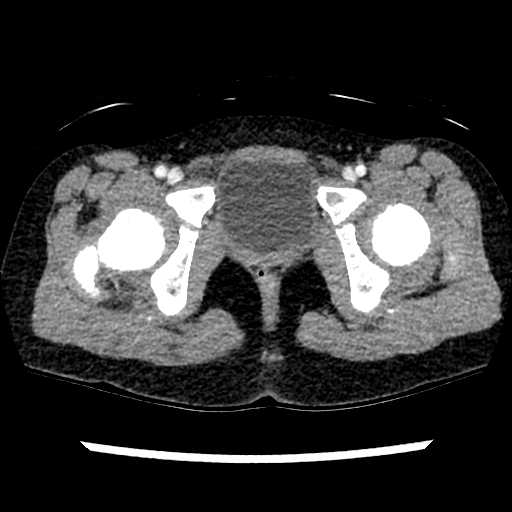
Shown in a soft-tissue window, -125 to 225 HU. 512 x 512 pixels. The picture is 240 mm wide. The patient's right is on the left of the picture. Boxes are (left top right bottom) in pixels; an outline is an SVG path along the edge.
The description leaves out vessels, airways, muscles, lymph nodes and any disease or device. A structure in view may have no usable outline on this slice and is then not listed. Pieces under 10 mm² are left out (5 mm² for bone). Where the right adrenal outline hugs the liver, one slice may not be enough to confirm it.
Axial CT, girl, 5 years old, IV contrast given.
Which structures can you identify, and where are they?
The bladder is at outline M256 158L295 161L312 170L318 231L309 246L280 255L257 256L240 251L225 240L216 205L218 178L229 162Z. Upper right femur: outline M126 208L144 210L159 222L165 233L164 252L156 263L138 270L116 269L99 262L93 281L102 295L101 298L92 297L74 278L72 264L76 255L98 240L114 217Z. Head of the left femur at outline M393 203H403L411 206L424 219L430 232V241L425 252L416 260L404 265L393 264L382 259L372 249L370 241L372 224L375 218L383 209Z. Remaining bones at outline M182 226L196 232L197 238L189 268L185 304L177 313L167 315L158 307L157 298L150 282L154 272L168 260L176 249Z; outline M203 186H210L213 189L214 200L211 206L202 216L201 224L196 227L181 218L166 201V197L169 194L179 190Z; outline M321 186H329L336 188H353L362 192L365 195V199L344 219L336 224L332 221L331 216L318 201V189Z; outline M347 224H351L354 227L355 239L362 253L372 263L388 274V283L381 293L378 303L368 311H362L354 307L350 299V280L341 243L336 234L337 229Z. Body surface (skin) at outline M248 114L306 118L389 138H442L462 146L483 164L510 210L511 272L510 301L493 348L480 369L460 379L426 385L382 399L314 409L271 401L224 408L188 406L105 385L54 379L28 365L1 301L0 264L1 251L18 210L41 171L59 155L78 146L133 145L218 118Z.